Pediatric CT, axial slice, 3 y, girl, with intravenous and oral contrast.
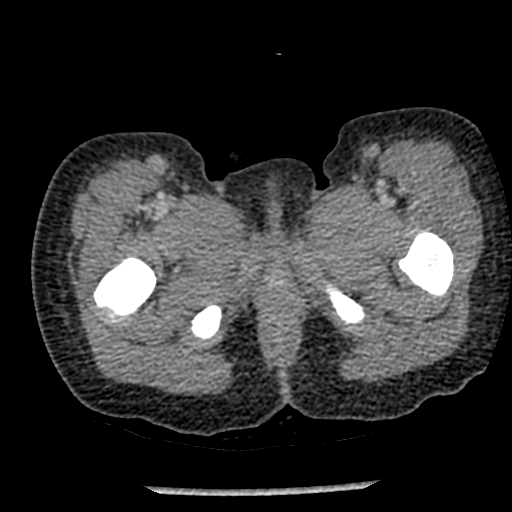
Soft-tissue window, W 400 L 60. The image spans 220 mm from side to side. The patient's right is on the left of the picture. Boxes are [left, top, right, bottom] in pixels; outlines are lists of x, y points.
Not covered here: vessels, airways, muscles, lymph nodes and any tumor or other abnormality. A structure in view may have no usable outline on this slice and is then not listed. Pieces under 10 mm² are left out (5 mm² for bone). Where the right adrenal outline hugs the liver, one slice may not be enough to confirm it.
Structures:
| Label | Position |
|---|---|
| Rectum | outline 272,302 293,304 302,312 299,345 292,362 288,366 271,366 267,364 260,350 257,335 257,314 262,306 |
| Right proximal femur | outline 126,258 136,258 147,264 156,276 156,283 148,297 135,310 119,321 112,320 102,312 95,298 95,291 104,276 |
| Left proximal femur | [399, 232, 452, 295] |
| Other bones | [191, 305, 221, 338]; outline 328,288 335,289 360,306 362,309 361,310 363,313 363,317 354,323 346,322 342,319 333,305 330,298 330,294 327,291 |
| Outer skin contour | outline 416,106 449,110 474,126 488,150 510,208 507,212 511,239 510,304 487,362 470,382 453,393 388,421 339,422 288,414 253,429 218,436 185,435 140,421 103,415 85,406 69,390 42,339 32,296 30,266 32,241 44,194 54,172 73,149 104,134 159,131 186,140 206,165 217,173 271,158 290,158 316,164 326,156 345,125 355,118 |